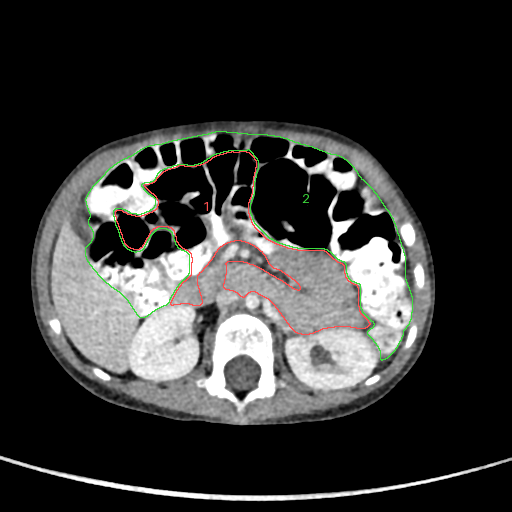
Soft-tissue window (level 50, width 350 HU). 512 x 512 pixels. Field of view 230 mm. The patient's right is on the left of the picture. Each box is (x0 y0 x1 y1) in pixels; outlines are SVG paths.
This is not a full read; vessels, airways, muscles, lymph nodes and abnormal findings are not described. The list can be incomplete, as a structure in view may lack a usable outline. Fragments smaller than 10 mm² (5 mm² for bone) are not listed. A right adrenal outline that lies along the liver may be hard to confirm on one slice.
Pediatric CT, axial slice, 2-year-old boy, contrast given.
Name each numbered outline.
1: small intestine
2: large intestine
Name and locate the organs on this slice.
- Spinal canal: outline M239 355L249 356L256 361L260 367V375L257 384L253 388L243 391H238L232 388L227 382L224 374L225 365L230 360Z
- Liver: outline M63 223L80 242L89 267L129 305L134 314L135 330L127 350L128 367L121 372L107 369L88 358L73 343L58 318L52 296L51 268Z
- Gallbladder: outline M76 203L84 204L87 211L88 215L86 224L91 231V237L87 243H84L74 233L66 219L68 210L72 205Z
- Duodenum: outline M216 265H220L223 268V280L221 285L215 292L213 299L210 302H206L202 294L199 277L208 269Z
- Small intestine: outline M231 151L249 152L256 160L248 203L254 226L277 244L298 250H324L342 263L345 276L358 287L359 310L370 323L367 327L335 326L309 334L297 333L267 298L254 291L242 297L225 289L227 261L253 264L293 288H300L289 276L273 268L261 251L240 240L221 246L197 276L202 299L200 305L170 304L178 287L191 274V254L178 244L174 231L167 226L154 228L139 249L128 247L122 238L115 211L122 210L136 216L151 212L158 201L144 184L153 182L167 169L178 165H199Z
- Large intestine: outline M215 131L280 136L339 155L377 194L395 223L405 255V278L412 296L409 324L387 358L380 359L378 347L367 334L374 324L362 312L360 285L348 278L345 263L323 248H297L279 243L254 223L250 203L258 161L248 149L217 153L194 165L178 164L165 168L153 181L141 185L155 198L152 209L141 214L121 208L113 211L119 235L128 249L141 250L156 229L166 228L172 232L177 246L189 254V273L166 305L139 317L128 301L92 268L85 256V247L93 237L85 201L92 186L114 164L146 146Z
- Right kidney: outline M173 306H189L195 311L192 326L199 348L197 361L187 374L177 379L154 381L140 377L132 371L128 361L130 344L138 328L148 317Z
- Left kidney: outline M333 328H351L363 332L377 348L378 360L366 378L350 387L334 390L316 389L295 375L287 360L284 342L290 337L308 336Z
- Skeleton: (51 320 59 331); (96 370 107 378); outline M238 314H246L258 319L265 325L271 336L274 389L269 396L247 400L248 395L258 386L261 368L246 353L235 355L226 362L223 368L225 388L232 394L234 398L232 400L210 393L204 385L213 372V355L218 329L223 322Z; (368 376 377 383); (401 225 414 244); (407 328 415 345); (414 266 423 285)
- Outer skin contour: outline M231 120L304 123L327 128L355 140L389 171L423 226L431 251L435 282L433 316L426 341L411 368L388 392L353 413L320 421L269 425L167 419L121 407L93 394L68 374L42 337L31 291L34 240L48 203L73 168L97 148L126 136L180 124Z